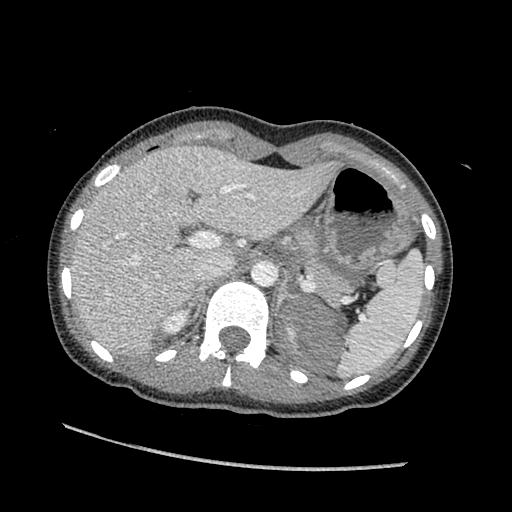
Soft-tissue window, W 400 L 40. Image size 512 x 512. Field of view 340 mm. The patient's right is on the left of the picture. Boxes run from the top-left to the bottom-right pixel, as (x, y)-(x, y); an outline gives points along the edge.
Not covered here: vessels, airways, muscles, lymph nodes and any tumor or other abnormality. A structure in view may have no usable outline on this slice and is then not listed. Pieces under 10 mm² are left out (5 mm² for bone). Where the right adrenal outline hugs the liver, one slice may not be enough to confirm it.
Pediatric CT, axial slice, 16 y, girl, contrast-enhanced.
Outlined structures:
Spinal canal at (218, 325)-(250, 350). The liver is at outline (182, 146) (215, 147) (251, 164) (280, 170) (302, 170) (333, 160) (344, 164) (296, 221) (269, 237) (253, 241) (205, 223) (180, 225) (178, 234) (189, 247) (224, 250) (233, 257) (233, 268) (217, 281) (200, 283) (179, 308) (161, 318) (146, 357) (123, 357) (101, 344) (79, 315) (72, 280) (76, 239) (86, 210) (104, 186) (143, 158). Gallbladder at (180, 226)-(192, 237). Spleen at outline (414, 247) (422, 258) (423, 279) (417, 314) (407, 336) (399, 348) (375, 368) (347, 378) (337, 377) (336, 368) (346, 332) (364, 316) (370, 301) (383, 289) (376, 279) (379, 267) (387, 262) (397, 266). Stomach: outline (348, 166) (368, 172) (398, 195) (408, 207) (414, 223) (413, 237) (404, 249) (363, 269) (352, 267) (333, 252) (323, 226) (324, 208) (332, 183) (337, 174). Pancreas: outline (302, 229) (309, 229) (315, 235) (319, 246) (318, 258) (328, 267) (329, 271) (336, 276) (344, 278) (355, 288) (355, 291) (352, 293) (344, 292) (340, 296) (340, 304) (336, 308) (328, 304) (316, 291) (315, 283) (306, 278) (306, 267) (302, 252) (294, 237) (294, 233). The right adrenal gland is at outline (200, 287) (203, 287) (204, 289) (204, 297) (200, 310) (195, 319) (193, 320) (193, 315) (198, 304) (195, 303) (189, 312) (187, 312) (185, 308). Left adrenal gland: outline (284, 274) (286, 274) (287, 276) (284, 286) (285, 290) (289, 293) (299, 295) (295, 298) (284, 298) (280, 303) (276, 314) (274, 315) (275, 301). The right kidney is at (161, 310)-(189, 334). Left kidney: (285, 313)-(322, 356). The bones are at (61, 268)-(71, 297); (70, 209)-(83, 229); outline (92, 341) (97, 342) (106, 349) (112, 357) (112, 360) (108, 361) (101, 358) (91, 346); outline (114, 165) (118, 167) (117, 173) (109, 181) (97, 186) (95, 184) (95, 179) (100, 172) (105, 168); (156, 349)-(176, 361); outline (231, 282) (240, 282) (253, 287) (263, 295) (267, 305) (266, 345) (264, 357) (257, 367) (250, 365) (248, 361) (236, 359) (251, 339) (249, 333) (238, 325) (224, 326) (218, 333) (218, 340) (221, 344) (219, 349) (224, 353) (224, 357) (219, 358) (211, 353) (203, 360) (199, 357) (205, 336) (209, 302) (217, 290); (222, 368)-(230, 386); (290, 370)-(307, 383); (344, 375)-(369, 389); (404, 321)-(421, 347); (421, 214)-(435, 238); (424, 265)-(434, 289). Skin surface: outline (192, 106) (229, 108) (276, 124) (310, 120) (353, 124) (391, 144) (422, 176) (439, 205) (449, 232) (453, 258) (451, 293) (431, 352) (416, 375) (393, 397) (378, 405) (334, 415) (290, 419) (219, 409) (179, 409) (146, 401) (125, 389) (108, 385) (84, 371) (66, 353) (54, 328) (46, 280) (50, 236) (62, 204) (82, 176) (120, 139) (155, 118).